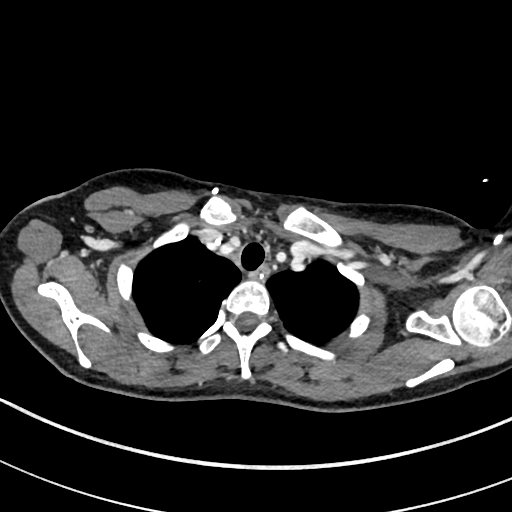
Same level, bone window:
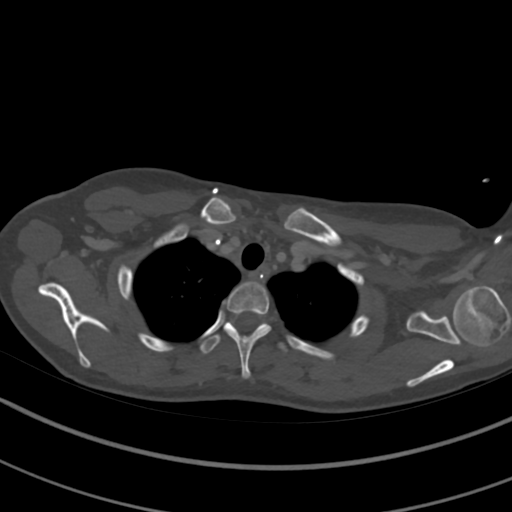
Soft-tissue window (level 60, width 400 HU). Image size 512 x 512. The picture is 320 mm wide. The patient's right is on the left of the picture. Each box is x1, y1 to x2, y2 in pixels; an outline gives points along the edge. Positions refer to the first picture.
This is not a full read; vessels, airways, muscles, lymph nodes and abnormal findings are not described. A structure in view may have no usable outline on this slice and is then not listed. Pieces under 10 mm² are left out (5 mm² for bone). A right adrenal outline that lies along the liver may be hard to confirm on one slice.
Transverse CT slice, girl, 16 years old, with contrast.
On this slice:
[{"structure": "right lung", "location": ["outline [188, 237, 196, 239, 216, 256, 228, 260, 241, 277, 221, 300, 215, 320, 198, 337, 187, 342, 167, 341, 150, 330, 136, 303, 134, 274, 138, 265, 155, 250]"]},
{"structure": "spinal canal", "location": ["outline [245, 311, 252, 312, 257, 316, 257, 325, 251, 331, 246, 332, 241, 331, 236, 327, 236, 317, 238, 314]"]},
{"structure": "esophagus", "location": ["x1=248 y1=265 x2=270 y2=280"]},
{"structure": "left lung", "location": ["outline [315, 262, 330, 264, 357, 291, 357, 308, 351, 320, 338, 333, 320, 342, 303, 339, 286, 328, 267, 286, 268, 281, 276, 274, 287, 271, 303, 272]"]},
{"structure": "bones", "location": ["outline [49, 282, 54, 282, 63, 286, 71, 296, 74, 305, 82, 313, 88, 314, 98, 319, 108, 329, 108, 331, 106, 331, 90, 323, 82, 323, 77, 328, 77, 345, 89, 360, 90, 365, 88, 367, 82, 365, 79, 361, 76, 343, 68, 327, 62, 319, 59, 304, 53, 298, 43, 296, 37, 290, 41, 284]", "outline [123, 264, 128, 267, 132, 272, 131, 287, 127, 299, 125, 299, 121, 295, 117, 283, 117, 273, 120, 266]", "outline [139, 333, 146, 333, 150, 336, 157, 338, 172, 348, 170, 350, 162, 352, 154, 351, 145, 346, 141, 342, 138, 336]", "outline [184, 224, 187, 226, 187, 234, 182, 239, 170, 241, 156, 247, 154, 246, 154, 243, 159, 238, 169, 233, 180, 234, 184, 229]", "outline [214, 196, 222, 199, 227, 203, 230, 207, 231, 212, 235, 216, 235, 219, 233, 221, 229, 223, 215, 225, 208, 223, 200, 216, 202, 208]", "outline [220, 310, 222, 310, 224, 314, 224, 320, 231, 322, 241, 336, 249, 336, 260, 324, 264, 322, 271, 328, 265, 335, 258, 338, 251, 347, 248, 358, 250, 375, 247, 378, 244, 378, 242, 376, 238, 347, 235, 341, 224, 330, 222, 324, 210, 334, 211, 336, 215, 334, 219, 335, 220, 339, 217, 344, 206, 353, 203, 353, 200, 349, 202, 342, 209, 337, 206, 336, 203, 338, 202, 335, 215, 323]", "outline [250, 281, 257, 282, 265, 289, 269, 301, 266, 313, 258, 314, 250, 310, 245, 310, 236, 314, 230, 311, 223, 302, 228, 299, 231, 293, 237, 287, 244, 282]", "outline [300, 207, 304, 208, 327, 223, 336, 231, 340, 237, 340, 240, 337, 243, 328, 244, 316, 241, 307, 236, 286, 229, 284, 227, 284, 222, 292, 212]", "outline [289, 335, 316, 348, 327, 351, 331, 353, 333, 357, 331, 359, 324, 359, 315, 355, 311, 355, 301, 350, 295, 349, 288, 342, 286, 337]", "x1=340 y1=267 x2=363 y2=285", "outline [362, 314, 366, 316, 369, 321, 366, 328, 358, 336, 353, 337, 350, 335, 351, 325, 354, 320]", "outline [419, 311, 425, 312, 434, 319, 445, 315, 449, 321, 451, 328, 458, 337, 460, 343, 451, 344, 436, 339, 424, 333, 409, 331, 406, 327, 406, 322, 412, 314]", "outline [444, 359, 450, 359, 454, 363, 453, 367, 450, 370, 425, 379, 413, 386, 408, 386, 406, 384, 406, 382, 409, 379, 420, 376]", "outline [475, 286, 488, 286, 495, 290, 510, 316, 506, 334, 494, 343, 485, 346, 475, 345, 464, 339, 457, 331, 452, 316, 457, 299, 466, 290]"]},
{"structure": "skin surface", "location": ["outline [125, 168, 159, 168, 249, 190, 343, 203, 415, 204, 441, 210, 478, 227, 496, 222, 510, 210, 510, 373, 421, 401, 351, 413, 323, 413, 234, 398, 153, 401, 95, 389, 67, 377, 20, 332, 1, 308, 0, 231, 33, 202, 74, 188, 101, 174]"]}]